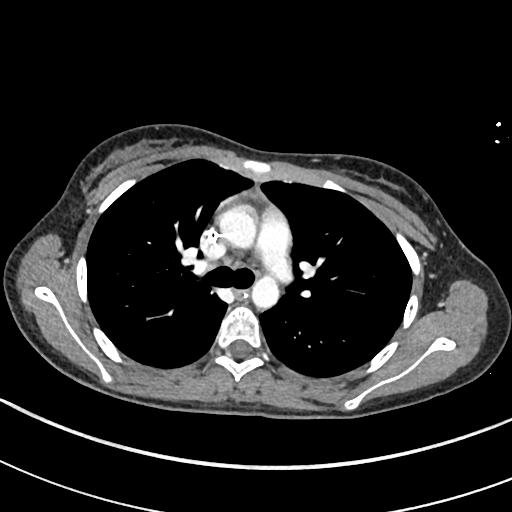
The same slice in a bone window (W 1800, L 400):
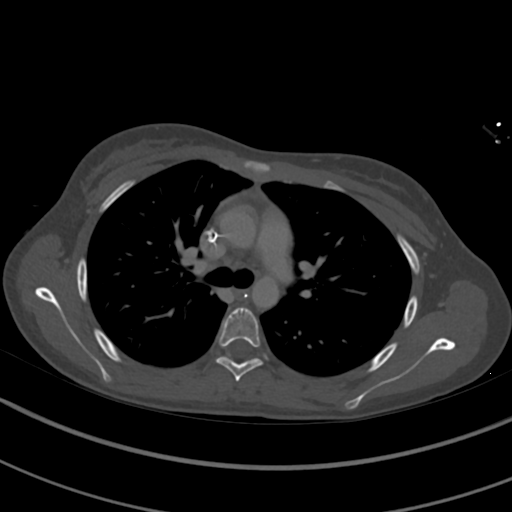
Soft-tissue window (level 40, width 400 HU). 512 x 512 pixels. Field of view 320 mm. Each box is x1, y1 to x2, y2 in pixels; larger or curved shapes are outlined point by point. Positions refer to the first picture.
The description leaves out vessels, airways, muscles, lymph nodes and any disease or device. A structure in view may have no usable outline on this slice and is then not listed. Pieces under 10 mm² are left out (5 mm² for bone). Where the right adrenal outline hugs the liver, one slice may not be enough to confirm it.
CT, axial slice, female, 16 years old, with contrast.
Anatomy:
- Spinal canal: x1=229 y1=339 x2=249 y2=358
- Right lung: outline [189, 160, 205, 160, 234, 172, 243, 179, 243, 187, 217, 204, 196, 245, 185, 247, 178, 231, 180, 220, 173, 223, 173, 244, 179, 263, 190, 268, 196, 282, 201, 282, 209, 272, 223, 266, 232, 272, 241, 270, 243, 285, 210, 285, 209, 294, 214, 294, 227, 306, 209, 348, 184, 365, 158, 367, 127, 355, 101, 327, 88, 297, 86, 257, 90, 238, 100, 217, 125, 192, 149, 176] with a hole [200, 205, 203, 206, 202, 211, 195, 222, 193, 215] with a hole [172, 308, 171, 316, 145, 320, 147, 316, 159, 315]
- Left lung: outline [267, 182, 303, 184, 349, 196, 391, 233, 409, 265, 411, 287, 399, 324, 370, 359, 352, 369, 324, 377, 302, 373, 281, 361, 266, 340, 260, 315, 278, 303, 297, 277, 290, 221, 263, 191, 262, 186] with a hole [320, 255, 324, 255, 326, 260, 316, 275, 308, 280, 300, 278, 297, 262, 305, 259, 314, 263] with a hole [302, 289, 309, 289, 312, 295, 303, 298, 299, 294]
- Thymus: outline [255, 186, 257, 186, 267, 198, 267, 202, 264, 202, 256, 196, 252, 195, 232, 199, 220, 208, 218, 207, 227, 198]
- Esophagus: x1=233 y1=290 x2=250 y2=303
- Right breast: outline [156, 136, 184, 137, 188, 138, 189, 141, 177, 147, 148, 153, 120, 163, 99, 175, 91, 182, 82, 194, 80, 192, 78, 187, 81, 180, 92, 167, 109, 152, 124, 144]
- Left breast: outline [340, 167, 353, 168, 400, 184, 409, 191, 410, 197, 404, 197, 386, 187, 338, 171, 337, 168]
- Skeleton: outline [40, 286, 48, 288, 55, 296, 67, 323, 83, 346, 102, 365, 110, 377, 108, 381, 106, 381, 102, 377, 102, 373, 96, 362, 71, 334, 57, 308, 51, 302, 43, 300, 35, 294, 35, 289]; x1=76 y1=258 x2=86 y2=301; outline [94, 329, 98, 329, 101, 331, 111, 342, 119, 356, 120, 361, 113, 360, 104, 352, 95, 338]; outline [129, 180, 133, 180, 133, 184, 120, 194, 105, 209, 100, 211, 100, 206, 104, 200, 118, 186]; outline [220, 356, 225, 356, 238, 364, 246, 360, 250, 360, 252, 358, 258, 358, 262, 361, 262, 364, 247, 371, 236, 381, 234, 375, 227, 368, 216, 362, 216, 358]; x1=218 y1=308 x2=259 y2=347; x1=244 y1=161 x2=269 y2=172; x1=324 y1=180 x2=343 y2=190; outline [439, 337, 445, 337, 453, 341, 455, 343, 454, 348, 451, 350, 435, 350, 430, 352, 427, 355, 425, 355, 413, 368, 397, 379, 383, 383, 370, 390, 355, 407, 350, 409, 345, 405, 346, 402, 352, 400, 380, 382, 397, 376, 407, 370, 427, 351, 429, 347]; outline [394, 342, 397, 343, 396, 348, 388, 359, 377, 369, 373, 371, 368, 371, 368, 369, 371, 366, 371, 361, 373, 358, 385, 347]; outline [398, 234, 411, 246, 416, 253, 419, 261, 419, 271, 417, 273, 415, 273, 412, 269, 397, 239]; x1=404 y1=296 x2=417 y2=327
- Outer skin contour: outline [149, 124, 194, 126, 270, 152, 351, 154, 396, 168, 429, 195, 463, 245, 493, 273, 510, 299, 510, 339, 489, 367, 470, 383, 414, 407, 353, 421, 157, 411, 123, 403, 87, 389, 51, 365, 24, 336, 1, 292, 1, 269, 26, 233, 52, 209, 74, 171, 91, 150, 115, 134]